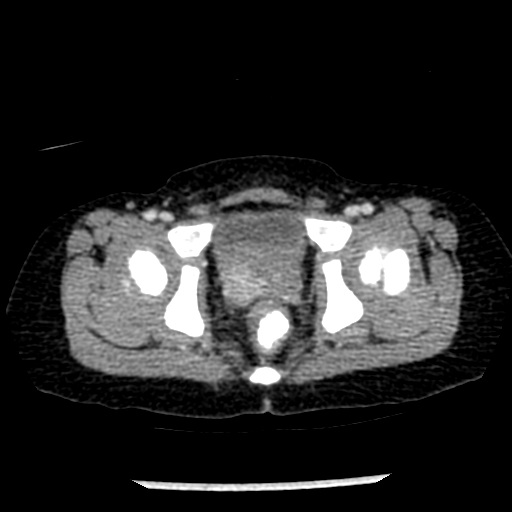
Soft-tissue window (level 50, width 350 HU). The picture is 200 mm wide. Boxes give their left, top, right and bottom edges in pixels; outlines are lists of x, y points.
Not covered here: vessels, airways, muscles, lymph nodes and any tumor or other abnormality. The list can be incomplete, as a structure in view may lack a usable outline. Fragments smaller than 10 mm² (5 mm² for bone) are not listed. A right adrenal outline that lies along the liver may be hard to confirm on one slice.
CT, axial slice, male under 2 years old, IV and oral contrast given.
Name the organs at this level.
Right femoral head, urinary bladder, prostate, rectum and left femoral head.
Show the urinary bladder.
Outline (266, 210) (284, 211) (297, 218) (305, 238) (304, 253) (287, 253) (245, 246) (220, 254) (214, 253) (212, 238) (222, 220) (242, 212).
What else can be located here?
Right femoral head: outline (136, 250) (154, 253) (167, 271) (167, 284) (155, 297) (137, 289) (124, 289) (120, 285) (118, 271) (124, 261)
Prostate: outline (243, 249) (280, 253) (296, 259) (302, 270) (301, 301) (288, 303) (276, 297) (263, 296) (242, 307) (233, 304) (220, 289) (217, 270) (226, 256)
Rectum: outline (262, 299) (274, 300) (283, 304) (287, 308) (291, 318) (291, 329) (286, 341) (273, 355) (265, 359) (260, 357) (252, 348) (245, 328) (248, 310) (253, 304)
Left femoral head: outline (377, 243) (389, 244) (404, 250) (409, 260) (411, 272) (410, 283) (402, 292) (392, 297) (384, 294) (374, 286) (365, 285) (358, 276) (357, 267) (360, 258) (370, 246)
Other bones: outline (185, 265) (195, 267) (199, 271) (196, 297) (198, 311) (204, 327) (202, 333) (198, 336) (191, 336) (182, 331) (170, 328) (166, 324) (164, 318) (166, 307) (180, 285) (182, 267); outline (203, 223) (209, 223) (212, 225) (210, 238) (208, 242) (196, 256) (180, 256) (168, 239) (168, 233) (178, 226) (191, 226); left=250, top=367, right=279, bottom=383; outline (307, 218) (344, 222) (349, 225) (351, 228) (351, 232) (349, 237) (340, 249) (334, 251) (323, 251) (308, 235) (305, 223); outline (334, 259) (340, 261) (340, 273) (343, 282) (361, 303) (363, 313) (356, 321) (332, 333) (326, 330) (322, 324) (322, 318) (327, 307) (327, 287) (322, 265)
Outer skin contour: outline (253, 155) (311, 158) (358, 182) (395, 182) (446, 188) (475, 203) (510, 250) (511, 258) (503, 318) (480, 376) (434, 395) (402, 403) (322, 409) (290, 415) (243, 414) (220, 419) (166, 415) (135, 408) (114, 409) (71, 401) (41, 391) (18, 349) (7, 305) (18, 273) (42, 231) (65, 212) (101, 196) (115, 192) (152, 192) (181, 170) (213, 160)